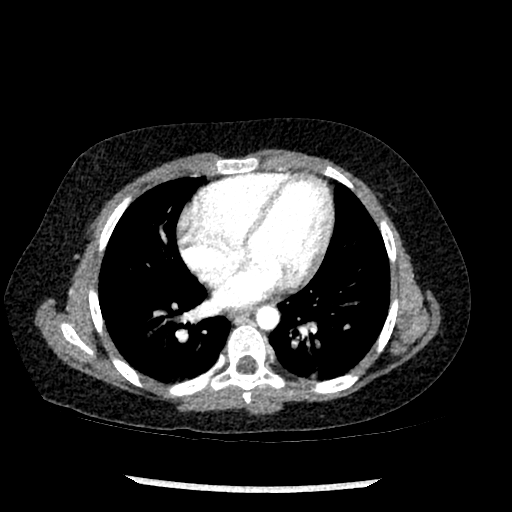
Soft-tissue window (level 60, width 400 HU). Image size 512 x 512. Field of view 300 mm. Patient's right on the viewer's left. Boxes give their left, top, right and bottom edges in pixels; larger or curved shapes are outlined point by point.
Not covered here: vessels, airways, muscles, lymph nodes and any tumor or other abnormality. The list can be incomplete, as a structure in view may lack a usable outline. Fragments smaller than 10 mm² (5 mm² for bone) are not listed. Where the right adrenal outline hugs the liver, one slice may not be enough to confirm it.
Axial CT image, female, 8 years old, contrast-enhanced.
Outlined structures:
Right lung at outline (180, 178) (202, 180) (177, 216) (175, 245) (189, 273) (205, 289) (205, 296) (181, 312) (176, 301) (169, 305) (169, 309) (152, 309) (149, 317) (137, 325) (160, 319) (144, 334) (146, 340) (163, 326) (173, 325) (163, 336) (163, 351) (169, 336) (179, 344) (186, 344) (190, 340) (189, 330) (209, 318) (224, 318) (229, 329) (215, 360) (206, 369) (160, 378) (135, 367) (116, 346) (100, 306) (100, 271) (112, 233) (130, 206) (149, 190) with a hole (166, 217) (164, 230) (168, 246) (163, 253) (157, 225) with a hole (200, 337) (204, 340) (195, 352) (193, 349). Left lung: outline (340, 184) (361, 203) (383, 241) (389, 268) (387, 311) (369, 348) (348, 369) (331, 375) (315, 363) (306, 369) (300, 366) (292, 370) (281, 363) (270, 342) (270, 335) (286, 320) (280, 305) (288, 306) (289, 298) (306, 287) (322, 265) (334, 234) (334, 190) with a hole (354, 299) (361, 299) (363, 303) (337, 307) (338, 303) with a hole (298, 315) (303, 320) (315, 319) (321, 326) (322, 350) (313, 351) (314, 362) (303, 344) (299, 347) (299, 354) (289, 349) (287, 331) (297, 323) (295, 318) with a hole (347, 321) (352, 327) (344, 333) (341, 326). The heart is at outline (282, 171) (315, 174) (331, 190) (333, 228) (321, 263) (309, 280) (286, 295) (256, 305) (226, 307) (193, 274) (180, 254) (176, 240) (180, 214) (193, 194) (211, 180) (233, 174). Esophagus: left=227, top=307, right=256, bottom=318. Bone: outline (64, 323) (69, 324) (73, 328) (78, 337) (92, 351) (91, 354) (89, 354) (64, 337) (61, 328) (61, 325); left=89, top=290, right=102, bottom=331; outline (126, 198) (129, 198) (129, 200) (116, 221) (104, 247) (101, 250) (99, 248) (99, 240) (102, 230) (114, 210); outline (115, 359) (122, 361) (135, 372) (140, 385) (132, 383) (117, 370) (113, 363); outline (221, 355) (224, 357) (224, 362) (221, 366) (217, 367) (213, 371) (209, 376) (206, 385) (203, 388) (191, 394) (183, 395) (174, 395) (170, 392) (170, 389) (172, 387) (192, 380) (208, 372) (215, 366); outline (242, 325) (248, 325) (264, 338) (266, 351) (263, 364) (272, 374) (283, 381) (281, 387) (276, 388) (269, 384) (264, 384) (261, 387) (256, 385) (251, 389) (243, 389) (239, 386) (229, 384) (215, 390) (210, 385) (213, 378) (223, 373) (229, 367) (228, 342) (233, 332) with a hole (246, 354) (253, 357) (258, 365) (258, 369) (252, 375) (239, 374) (235, 370) (235, 365) (239, 358); left=216, top=158, right=256, bottom=173; left=242, top=392, right=250, bottom=402; left=315, top=375, right=357, bottom=393; left=325, top=167, right=352, bottom=187; outline (396, 300) (398, 307) (395, 322) (385, 345) (380, 351) (378, 351) (380, 334) (392, 304); outline (383, 221) (388, 226) (394, 238) (396, 248) (394, 260) (392, 260) (388, 255) (384, 239) (382, 236) (381, 222). Body surface (skin): outline (264, 118) (311, 118) (351, 126) (390, 147) (421, 179) (454, 237) (469, 281) (467, 329) (447, 367) (424, 391) (393, 411) (346, 427) (300, 433) (215, 435) (145, 429) (89, 417) (48, 400) (37, 387) (22, 358) (10, 325) (4, 294) (16, 264) (73, 163) (95, 144) (139, 128).